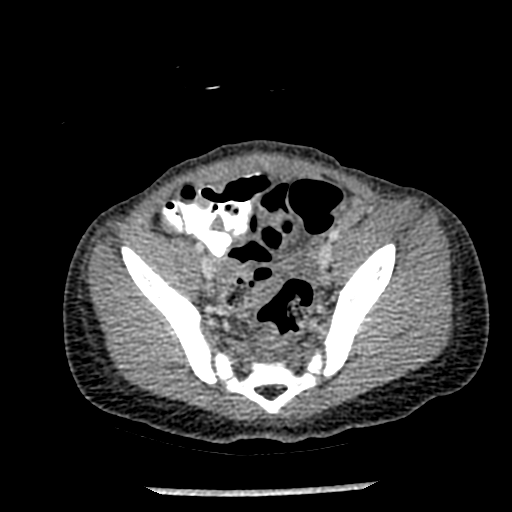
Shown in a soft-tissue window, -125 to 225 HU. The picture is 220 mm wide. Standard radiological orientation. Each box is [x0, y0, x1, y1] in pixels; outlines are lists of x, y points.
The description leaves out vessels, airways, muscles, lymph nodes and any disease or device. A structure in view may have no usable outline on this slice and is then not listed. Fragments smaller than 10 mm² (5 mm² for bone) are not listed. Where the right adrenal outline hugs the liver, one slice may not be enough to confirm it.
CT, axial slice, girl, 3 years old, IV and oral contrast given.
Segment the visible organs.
Small intestine at outline 259,168 270,171 276,178 252,201 246,215 247,232 229,245 220,257 213,255 198,238 174,229 166,221 165,205 182,184 208,184 229,180. Large intestine: outline 295,177 315,177 332,182 344,190 345,201 313,254 311,278 315,303 304,332 291,345 268,349 260,344 258,329 245,318 229,312 224,305 226,290 239,271 228,262 226,253 249,235 248,218 258,197 279,180. Bones at outline 123,247 132,250 197,310 200,316 199,329 209,349 210,367 215,375 215,382 208,383 196,375 179,338 174,332 172,333 174,330 170,323 143,294 130,275 123,259; outline 218,354 222,354 228,359 232,372 231,376 238,382 242,382 249,377 254,371 254,364 280,364 296,378 300,378 307,373 311,374 315,379 315,383 294,395 276,412 269,412 242,393 228,389 227,381 231,378 223,379 217,374 215,358 with a hole 269,383 282,383 287,389 273,400 267,400 253,389 256,386; [308, 354, 321, 373]; outline 388,244 392,244 395,249 390,278 359,325 343,364 327,376 323,372 327,359 325,341 339,293 357,269 372,254. The skin surface is at outline 248,140 274,140 314,148 358,170 420,190 438,200 459,219 472,240 481,265 489,312 486,349 478,369 468,382 398,420 294,443 245,441 218,444 187,439 107,413 84,396 70,371 62,323 66,277 83,234 104,211 140,191 177,164 214,148.